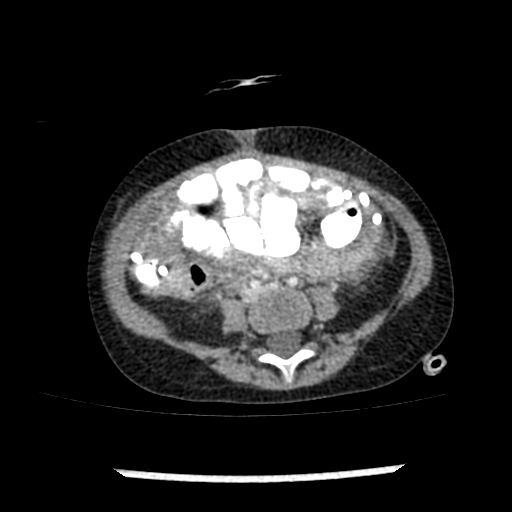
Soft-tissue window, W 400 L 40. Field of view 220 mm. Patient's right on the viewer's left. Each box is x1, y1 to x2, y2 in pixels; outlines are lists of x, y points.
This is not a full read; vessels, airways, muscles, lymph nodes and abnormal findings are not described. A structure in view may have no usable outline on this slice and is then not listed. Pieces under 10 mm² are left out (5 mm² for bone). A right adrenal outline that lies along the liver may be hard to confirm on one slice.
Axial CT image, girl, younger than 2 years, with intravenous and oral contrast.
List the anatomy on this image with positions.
Large intestine: outline [153, 222, 159, 224, 164, 238, 174, 241, 189, 256, 200, 258, 210, 266, 212, 280, 205, 292, 188, 300, 148, 296, 135, 286, 128, 270, 132, 246, 139, 231]; x1=196 y1=203 x2=215 y2=217. The small intestine is at outline [243, 159, 301, 168, 368, 194, 380, 206, 387, 220, 389, 249, 385, 258, 356, 283, 343, 276, 311, 277, 298, 272, 277, 277, 260, 268, 229, 273, 217, 270, 203, 257, 192, 256, 175, 239, 164, 235, 157, 218, 157, 207, 165, 195, 189, 178]. Spinal canal at x1=267 y1=330 x2=299 y2=357. The bones are at outline [302, 349, 311, 350, 313, 354, 309, 357, 302, 359, 296, 364, 293, 369, 293, 376, 290, 380, 286, 378, 285, 374, 278, 366, 273, 363, 263, 362, 259, 359, 262, 355, 270, 353, 286, 360]. Skin surface at outline [297, 127, 324, 130, 356, 144, 397, 173, 424, 204, 443, 240, 451, 275, 451, 316, 445, 332, 410, 369, 386, 383, 367, 389, 302, 399, 237, 401, 229, 398, 189, 399, 159, 393, 137, 383, 116, 364, 106, 348, 90, 303, 90, 253, 96, 227, 108, 201, 139, 162, 183, 138, 203, 132].